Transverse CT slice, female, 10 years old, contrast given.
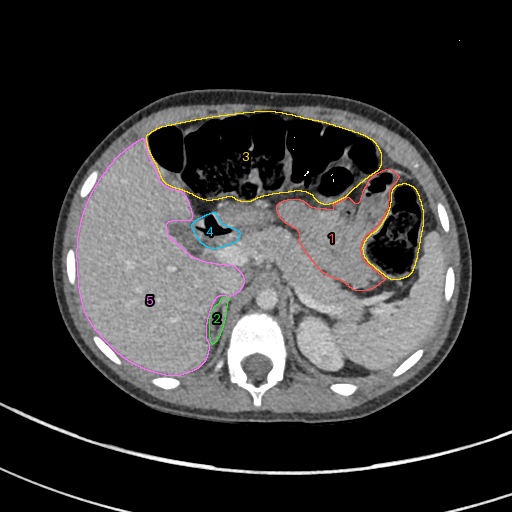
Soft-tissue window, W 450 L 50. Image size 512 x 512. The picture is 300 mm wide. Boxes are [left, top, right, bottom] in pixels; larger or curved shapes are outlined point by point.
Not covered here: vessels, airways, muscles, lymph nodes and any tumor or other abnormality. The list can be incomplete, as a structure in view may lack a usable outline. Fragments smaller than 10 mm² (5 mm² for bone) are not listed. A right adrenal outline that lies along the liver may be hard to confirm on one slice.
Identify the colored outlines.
1: small intestine
2: right adrenal gland
3: large intestine
4: duodenum
5: liver
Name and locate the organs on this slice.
[{"structure": "spinal canal", "location": ["[243, 353, 271, 379]"]},
{"structure": "liver", "location": ["outline 141,138 145,140 159,180 165,186 184,193 191,208 190,220 172,220 166,224 168,235 191,256 206,262 235,266 244,278 238,292 218,296 211,306 206,324 209,350 205,361 198,368 180,375 144,369 118,354 88,320 78,287 77,236 88,198 113,160"]},
{"structure": "gallbladder", "location": ["outline 173,222 182,222 190,228 197,241 204,248 203,252 199,256 191,254 170,235 168,230 168,224"]},
{"structure": "spleen", "location": ["outline 433,230 437,231 441,241 444,281 439,309 427,335 409,355 386,369 370,370 350,360 345,356 332,325 338,321 362,324 374,314 395,313 407,300 419,275 419,259 424,253 423,239"]},
{"structure": "stomach", "location": ["[218, 203, 276, 228]"]},
{"structure": "pancreas", "location": ["outline 269,226 280,226 288,230 321,273 349,290 365,305 366,310 359,321 348,322 336,318 333,314 340,309 336,305 319,301 293,285 266,253 249,253 244,249 240,242 241,237"]},
{"structure": "duodenum", "location": ["[191, 212, 240, 248]"]},
{"structure": "small intestine", "location": ["outline 385,169 394,171 399,177 389,191 385,215 365,236 360,247 363,259 385,279 371,289 355,290 315,265 299,243 298,231 280,218 276,205 283,200 300,199 312,207 332,209 333,204 346,197 357,203 368,180"]},
{"structure": "large intestine", "location": ["outline 254,111 292,114 363,134 378,146 381,165 345,197 329,204 320,203 311,194 300,190 264,195 251,201 240,201 231,196 206,200 162,180 147,147 147,134 161,126", "outline 402,183 413,186 419,195 423,209 423,226 412,272 400,279 390,279 367,261 362,247 366,238 385,218 390,206 392,189"]},
{"structure": "right adrenal gland", "location": ["outline 222,297 229,298 226,307 225,319 219,337 214,343 211,344 209,337 209,318 213,307 219,302"]},
{"structure": "left adrenal gland", "location": ["outline 287,286 293,296 294,302 310,311 310,313 308,314 300,310 298,313 295,313 293,315 295,330 292,330 290,325 288,305 289,297 285,288"]},
{"structure": "left kidney", "location": ["[296, 316, 343, 372]"]},
{"structure": "bones", "location": ["[66, 250, 75, 282]", "[80, 172, 96, 196]", "outline 95,337 98,337 115,354 120,361 119,363 116,363 110,359 98,347 94,341", "[153, 377, 179, 389]", "outline 251,314 265,314 277,324 285,350 282,378 261,395 259,405 254,404 254,398 247,389 231,380 228,365 228,350 232,331 243,317 with a hole 256,351 269,357 273,363 273,367 267,376 267,382 258,388 245,381 246,376 240,366 240,361 244,356", "[331, 383, 356, 396]", "outline 418,350 422,351 422,354 419,359 405,371 395,376 393,374 394,372 411,355", "[438, 204, 448, 231]", "[445, 268, 454, 299]"]},
{"structure": "skin surface", "location": ["outline 215,88 325,94 374,106 400,121 421,141 457,201 471,255 469,300 461,329 447,355 428,377 405,395 366,417 326,425 294,422 251,425 159,411 141,403 109,380 80,350 64,323 54,290 52,250 60,208 75,174 103,139 141,108 178,92"]}]